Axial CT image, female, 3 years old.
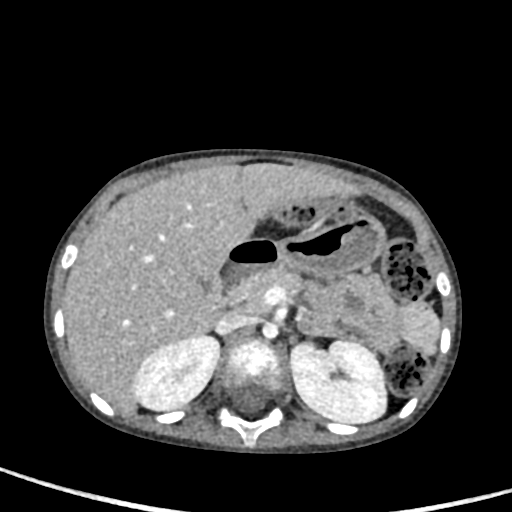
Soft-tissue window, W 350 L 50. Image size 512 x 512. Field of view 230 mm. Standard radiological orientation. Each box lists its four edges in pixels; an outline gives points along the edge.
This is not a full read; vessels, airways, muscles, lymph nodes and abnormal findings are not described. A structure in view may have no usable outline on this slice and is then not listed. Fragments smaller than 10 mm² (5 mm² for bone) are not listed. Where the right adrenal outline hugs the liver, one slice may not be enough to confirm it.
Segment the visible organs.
Spinal canal: left=232, top=383, right=269, bottom=413. Liver at outline (258, 163) (283, 164) (321, 172) (352, 184) (360, 193) (287, 199) (265, 213) (248, 235) (229, 247) (211, 274) (199, 274) (195, 279) (198, 291) (210, 296) (220, 311) (211, 328) (172, 339) (146, 354) (130, 375) (131, 396) (137, 408) (130, 414) (120, 413) (85, 382) (68, 349) (65, 288) (84, 242) (120, 199) (144, 185) (209, 166). Gallbladder at left=197, top=275, right=211, bottom=294. The stomach is at outline (360, 213) (374, 214) (385, 228) (385, 246) (375, 259) (349, 271) (321, 276) (301, 273) (285, 264) (278, 246) (280, 240). The pancreas is at outline (276, 269) (286, 270) (296, 274) (301, 281) (301, 285) (295, 291) (279, 284) (272, 284) (266, 287) (261, 295) (262, 304) (266, 309) (259, 314) (244, 313) (236, 310) (232, 306) (234, 296) (247, 281) (258, 273). Duodenum at outline (254, 238) (269, 238) (272, 240) (279, 250) (283, 267) (263, 269) (254, 273) (235, 290) (227, 304) (220, 307) (214, 299) (214, 275) (216, 269) (235, 244). Small intestine: outline (354, 272) (365, 275) (378, 273) (389, 295) (400, 304) (424, 300) (429, 305) (441, 325) (439, 347) (434, 356) (430, 357) (410, 341) (398, 341) (379, 356) (358, 341) (314, 336) (297, 330) (295, 315) (303, 281). Large intestine at left=270, top=198, right=352, bottom=227; outline (395, 237) (405, 237) (414, 241) (421, 247) (432, 264) (434, 270) (433, 289) (423, 299) (402, 303) (390, 294) (383, 281) (381, 274) (382, 256) (389, 241); left=382, top=342, right=431, bottom=397. Right kidney: outline (198, 335) (215, 338) (220, 347) (215, 369) (199, 394) (183, 406) (170, 411) (153, 411) (139, 404) (133, 392) (133, 376) (139, 364) (167, 344). Left kidney: outline (337, 340) (359, 344) (377, 360) (387, 400) (385, 413) (377, 419) (357, 424) (333, 421) (314, 412) (298, 394) (290, 367) (293, 346) (309, 341) (318, 349) (328, 350) (330, 344). Bones: left=54, top=313, right=63, bottom=334; left=62, top=246, right=76, bottom=266; left=92, top=395, right=111, bottom=413; left=159, top=412, right=181, bottom=423; outline (275, 410) (278, 410) (281, 414) (278, 423) (262, 431) (258, 435) (255, 442) (252, 444) (247, 443) (237, 430) (232, 427) (224, 425) (221, 419) (221, 415) (225, 411) (232, 416) (246, 422) (256, 422) (266, 418); left=234, top=344, right=274, bottom=373; left=330, top=424, right=354, bottom=433; left=401, top=400, right=415, bottom=416; left=437, top=275, right=449, bottom=294; left=441, top=330, right=449, bottom=350. Skin surface at outline (220, 148) (289, 150) (355, 162) (396, 181) (424, 209) (441, 236) (457, 273) (461, 293) (461, 334) (457, 356) (443, 388) (427, 411) (409, 428) (372, 445) (338, 452) (259, 454) (211, 451) (151, 441) (115, 429) (88, 412) (69, 391) (53, 362) (44, 331) (44, 292) (48, 269) (64, 232) (102, 186) (131, 166) (167, 154).